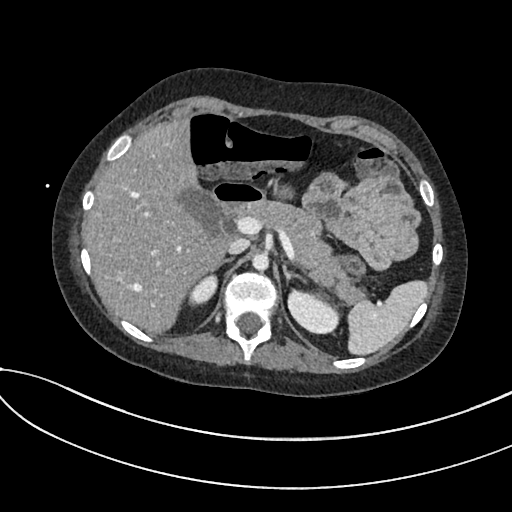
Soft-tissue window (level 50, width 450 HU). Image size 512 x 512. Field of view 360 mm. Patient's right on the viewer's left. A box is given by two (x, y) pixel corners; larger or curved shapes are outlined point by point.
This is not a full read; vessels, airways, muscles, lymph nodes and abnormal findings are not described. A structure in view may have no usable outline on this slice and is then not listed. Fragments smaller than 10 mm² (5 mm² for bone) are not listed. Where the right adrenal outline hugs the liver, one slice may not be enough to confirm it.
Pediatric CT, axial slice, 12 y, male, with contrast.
Structures:
- Liver: outline (185, 116) (189, 118) (189, 151) (199, 187) (189, 186) (175, 199) (201, 225) (209, 238) (216, 240) (222, 234) (236, 234) (238, 237) (229, 243) (214, 267) (191, 284) (174, 324) (166, 331) (156, 332) (117, 316) (105, 305) (92, 276) (83, 227) (95, 200) (94, 193) (108, 167) (149, 129); area 93.1 cm²
- Gallbladder: outline (191, 188) (202, 189) (210, 194) (219, 211) (225, 217) (230, 218) (233, 221) (236, 227) (233, 233) (222, 231) (218, 237) (211, 237) (206, 233) (203, 225) (178, 201) (178, 196); area 7.4 cm²
- Right kidney: (185, 274)-(218, 308); area 3.5 cm²
- Large bowel: outline (199, 113) (225, 114) (267, 134) (309, 135) (317, 142) (316, 151) (308, 163) (295, 173) (271, 174) (252, 182) (235, 179) (206, 181) (197, 171) (190, 148) (190, 118); (338, 253)-(367, 279); (352, 146)-(399, 178); area 39.3 cm²
- Right adrenal: outline (234, 255) (236, 257) (234, 260) (224, 263) (212, 272) (210, 271) (225, 258)
- Duodenum: (212, 181)-(266, 216); area 6.6 cm²
- Vertebral canal: (237, 313)-(260, 333)
- Pancreas: outline (264, 200) (285, 202) (316, 217) (320, 222) (319, 232) (322, 239) (332, 249) (344, 272) (367, 295) (367, 299) (351, 305) (343, 303) (330, 290) (298, 268) (292, 243) (281, 228) (264, 227) (255, 216) (238, 217) (245, 209); area 21.6 cm²
- Stomach: (273, 183)-(296, 200); area 1.6 cm²
- Left adrenal: outline (282, 264) (286, 265) (288, 270) (305, 277) (309, 281) (309, 285) (305, 284) (296, 277) (292, 277) (289, 280) (287, 287) (285, 276) (282, 271); area 1.2 cm²
- Left kidney: (287, 289)-(339, 333); area 8.0 cm²
- Small bowel: outline (322, 170) (329, 170) (353, 186) (369, 178) (399, 178) (422, 216) (415, 229) (419, 240) (417, 252) (404, 261) (394, 261) (384, 271) (376, 271) (358, 250) (325, 229) (321, 219) (301, 203) (305, 188); area 38.6 cm²
- Spleen: outline (312, 289) (321, 289) (326, 292) (340, 304) (339, 309) (337, 311) (324, 298) (314, 293); outline (414, 280) (424, 281) (427, 290) (405, 326) (373, 353) (366, 355) (350, 353) (347, 349) (350, 310) (362, 301) (369, 301) (380, 306) (396, 286); area 18.1 cm²
- Bone: (81, 249)-(90, 273); (83, 192)-(93, 209); outline (123, 136) (127, 136) (130, 139) (128, 148) (119, 157) (111, 160) (108, 159) (108, 152) (116, 141); outline (123, 321) (137, 328) (146, 335) (150, 339) (150, 341) (140, 339) (129, 333) (122, 325); outline (245, 273) (257, 274) (268, 279) (275, 291) (275, 299) (268, 309) (267, 316) (270, 336) (255, 346) (249, 359) (245, 359) (244, 350) (241, 345) (226, 332) (228, 311) (226, 290) (234, 277) with a hole (248, 310) (256, 312) (266, 322) (258, 331) (258, 334) (250, 340) (241, 337) (239, 330) (234, 324) (234, 320) (242, 312); (334, 358)-(364, 368); (410, 303)-(426, 326); (420, 181)-(433, 205); (433, 244)-(442, 264)
- Body surface (skin): outline (195, 68) (240, 70) (284, 82) (331, 82) (358, 86) (395, 101) (418, 123) (447, 176) (459, 207) (467, 245) (465, 289) (457, 322) (443, 349) (426, 366) (399, 381) (364, 393) (306, 399) (252, 388) (180, 383) (118, 359) (82, 328) (64, 299) (52, 259) (52, 224) (60, 188) (80, 153) (111, 120) (161, 80)